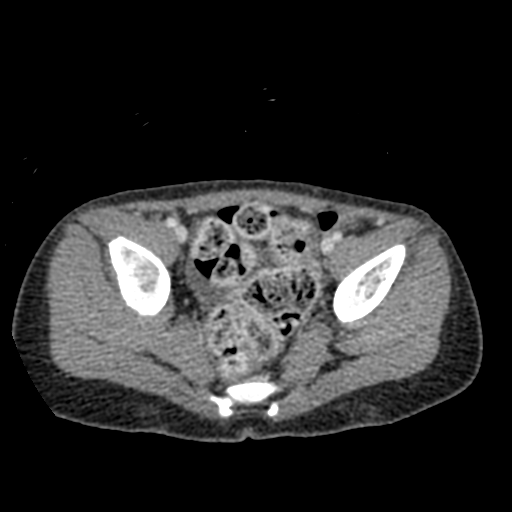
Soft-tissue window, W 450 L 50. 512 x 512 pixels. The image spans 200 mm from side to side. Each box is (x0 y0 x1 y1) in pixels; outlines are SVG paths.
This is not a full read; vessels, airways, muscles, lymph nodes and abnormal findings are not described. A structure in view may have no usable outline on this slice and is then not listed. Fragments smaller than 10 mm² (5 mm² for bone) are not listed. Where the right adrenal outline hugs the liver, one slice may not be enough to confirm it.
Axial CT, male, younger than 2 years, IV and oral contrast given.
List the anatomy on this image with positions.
| Label | Position |
|---|---|
| Urinary bladder | outline M186 255L191 266L202 279L215 286L229 289L236 300L227 299L221 301L209 310L204 311L199 305L186 280L184 273Z; (187 215 201 245) |
| Large intestine | outline M244 201L263 202L291 211L334 210L352 221L348 227L326 233L315 244L314 259L323 280L322 293L287 341L280 339L272 327L247 308L230 288L205 279L189 257V247L198 224L214 210Z |
| Rectum | outline M228 301L237 303L262 319L279 343L276 355L268 364L236 379H223L218 373L202 324L204 318L214 308Z |
| Bones | outline M119 236L149 250L161 261L168 273L170 282L168 297L160 310L153 315H141L126 303L121 294L108 245Z; (210 396 232 416); (227 382 275 401); outline M399 244L404 247L405 255L394 280L381 301L364 316L351 322H343L339 319L334 311L333 302L336 290L343 279L362 264Z |
| Skin surface | outline M211 179L301 182L408 204L429 215L444 230L457 251L479 312L482 354L470 383L449 399L404 419L309 437L201 442L93 427L57 413L32 379L13 330L20 286L42 241L65 215L90 200L125 190Z |